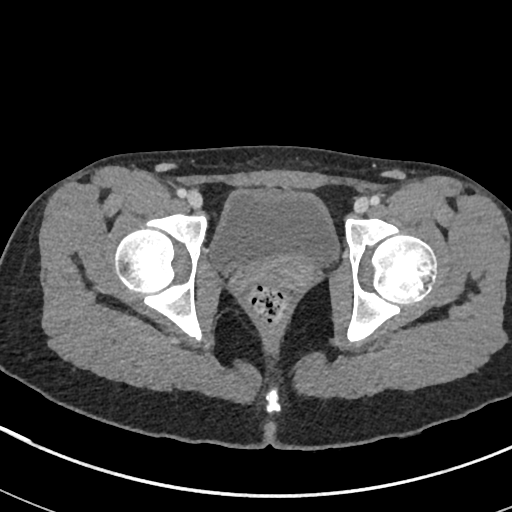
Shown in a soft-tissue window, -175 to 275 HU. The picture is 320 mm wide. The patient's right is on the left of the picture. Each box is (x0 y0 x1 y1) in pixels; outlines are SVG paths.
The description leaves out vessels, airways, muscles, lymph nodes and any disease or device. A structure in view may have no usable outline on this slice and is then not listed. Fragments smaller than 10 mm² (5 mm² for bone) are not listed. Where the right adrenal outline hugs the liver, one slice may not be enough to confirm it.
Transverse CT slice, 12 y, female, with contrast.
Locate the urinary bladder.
Outline M241 188L287 189L317 195L325 204L333 224L337 260L329 266H320L297 255H280L218 269L208 255V248L230 194Z; 32.4 cm².
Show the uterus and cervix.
Outline M280 257H296L316 265L319 271L316 280L302 292L292 293L268 283H243L239 279V271L243 266L260 260Z; 8.2 cm².
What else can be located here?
Rectum: outline M255 285L272 286L287 292L293 297L285 317L278 328L272 333L266 331L260 325L244 300L246 292Z; 6.2 cm²
Right femoral head: outline M143 229H153L166 235L171 240L174 251V257L171 261L174 272L173 279L164 288L151 293H141L129 289L121 281L115 269V251L119 242L129 233Z; 12.5 cm²
Left femoral head: outline M397 234L422 240L431 248L436 258L435 283L429 293L415 303L404 304L390 301L382 297L373 287L375 268L371 262L372 253L382 241Z; 14.7 cm²
Other bones: outline M174 214L202 215L206 220L193 282L194 307L201 332V337L198 340L186 333L167 316L144 302V298L149 294H158L172 286L184 284L190 277L192 262L186 245L165 230L146 224L152 219Z; (266 390 279 411); outline M349 218L362 220L376 218L395 226L398 230L395 234L365 246L358 264L357 280L365 292L374 293L396 305L400 310L382 322L369 335L356 341H350L347 337L354 306L352 266L345 228Z
Skin surface: outline M262 145L304 146L436 164L467 176L510 206L509 400L493 403L461 419L408 437L385 439L349 449L296 453L271 448L232 449L135 435L63 409L1 373V248L24 212L43 192L89 164L117 154Z